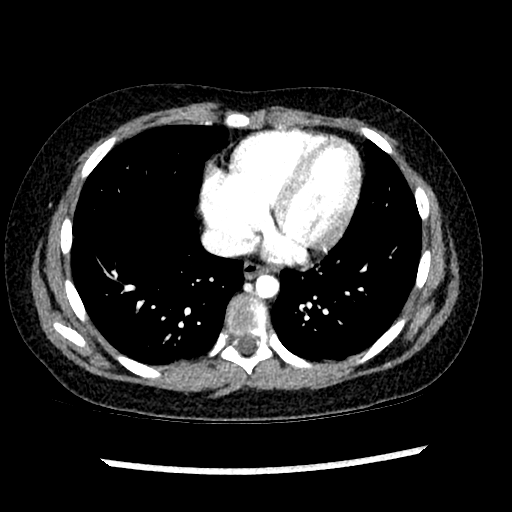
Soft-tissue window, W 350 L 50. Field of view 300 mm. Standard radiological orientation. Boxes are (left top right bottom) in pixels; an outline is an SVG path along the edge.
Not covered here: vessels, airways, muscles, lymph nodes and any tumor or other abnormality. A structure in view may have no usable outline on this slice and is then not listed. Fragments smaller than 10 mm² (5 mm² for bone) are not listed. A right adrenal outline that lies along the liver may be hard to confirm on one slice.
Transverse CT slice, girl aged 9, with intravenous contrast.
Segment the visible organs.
Spinal canal: (239 336 256 353). Right lung at outline M165 126H212L227 132L226 139L203 162L191 217L197 224V238L205 251L218 258L239 261L243 281L228 299L219 332L207 349L197 355L187 350L179 355L172 353L167 359L151 363L115 347L92 320L74 282L72 245L76 239L74 215L78 201L94 169L121 144Z with a hole M94 254L108 270L113 268L115 260L120 278L138 288L120 295L122 286L101 272Z with a hole M142 297L146 302L135 316L133 307Z with a hole M187 305L192 313L184 318L183 309Z with a hole M180 319L184 320V329L182 338L174 347L173 340L179 332L175 324Z with a hole M172 330V337L162 345L161 340Z. Left lung at outline M367 141L393 161L415 202L421 222V246L415 278L397 314L368 345L341 359L321 354L319 358L311 359L293 353L280 340L272 322V309L282 291L280 276L288 270L298 272L303 281L304 275L310 271L319 276L323 273L321 268L326 264L325 258L344 237L368 177L364 150Z with a hole M368 260V270L359 274L357 271Z with a hole M359 285L365 288L367 297L355 290Z with a hole M345 289L350 291L355 303L343 294Z with a hole M315 293L318 298L308 313L310 319L302 327L300 313L294 312L300 303Z with a hole M316 302L325 305L330 312L324 316L315 307Z. Heart: outline M288 128L320 131L350 143L359 156L360 190L343 232L328 251L303 265L277 267L228 253L211 243L202 227L199 199L209 164L229 144L254 132Z. The esophagus is at (244 262 265 279). Skeleton at outline M55 323L61 324L74 330L82 337L84 344L80 346L64 337L54 327Z; (60 220 72 253); outline M66 281H69L72 284L81 300L84 309V318L82 320L76 315L67 298L65 291Z; outline M111 138H114V140L109 149L95 166L86 175L83 176L82 170L88 158L99 146Z; outline M119 357H124L143 364L155 370L159 374L155 377H144L134 373L120 362L118 359Z; (211 334 226 355); outline M256 303L258 305L261 304L264 308V330L267 337L265 343L271 351V354L269 357L260 360L252 368L251 372L248 373L240 365L222 357V352L227 347L231 346L240 357L246 359L251 358L256 354L259 347L258 343L261 340V337L259 335L253 334L250 331L258 326V323L254 319V311L251 309V307Z; (227 114 248 125); outline M272 334L276 336L280 343L290 353L306 362L309 366L298 367L285 361L270 345L269 340Z; outline M402 320L403 325L397 335L377 353L361 361L372 346L390 328Z; outline M363 128L372 130L379 134L389 144L391 151H385L367 137L362 131Z; (415 188 429 218); (417 251 430 287). The outer skin contour is at outline M164 83L198 84L231 90L303 86L356 90L396 106L434 139L455 169L471 202L481 241L483 272L479 302L467 338L454 360L432 383L405 397L333 417L279 423H210L156 419L94 405L71 393L46 368L25 343L16 326L1 270V245L18 189L44 143L76 110L116 90Z.